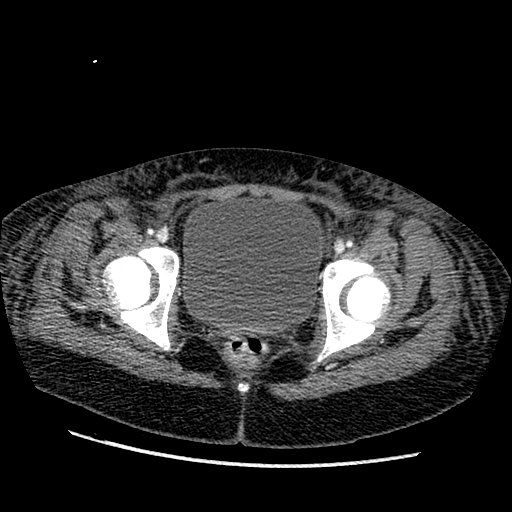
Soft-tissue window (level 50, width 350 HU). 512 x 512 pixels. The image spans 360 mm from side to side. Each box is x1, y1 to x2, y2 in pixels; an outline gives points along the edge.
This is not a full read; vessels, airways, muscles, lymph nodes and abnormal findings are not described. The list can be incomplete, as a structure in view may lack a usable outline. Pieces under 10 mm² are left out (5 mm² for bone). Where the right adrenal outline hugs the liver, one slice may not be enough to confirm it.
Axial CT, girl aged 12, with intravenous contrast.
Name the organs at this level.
Right femoral head, urinary bladder, rectum and left femoral head.
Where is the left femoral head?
At x1=348 y1=276 x2=389 y2=321.
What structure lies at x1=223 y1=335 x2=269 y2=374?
Rectum.
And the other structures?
- Right femoral head: x1=103 y1=256 x2=150 y2=309
- Urinary bladder: outline [237, 198, 299, 203, 314, 216, 321, 228, 323, 248, 315, 278, 315, 301, 307, 316, 294, 327, 277, 332, 217, 329, 199, 321, 186, 305, 183, 295, 183, 240, 188, 217, 194, 208, 202, 204]
- Other bones: outline [155, 246, 172, 251, 178, 259, 176, 283, 167, 313, 166, 325, 169, 341, 167, 349, 135, 330, 124, 322, 120, 316, 125, 310, 149, 305, 158, 296, 159, 274, 139, 254, 143, 249]; outline [343, 259, 366, 263, 371, 266, 372, 271, 367, 275, 356, 276, 343, 285, 338, 296, 339, 308, 347, 316, 354, 316, 372, 324, 374, 330, 361, 341, 326, 355, 324, 352, 322, 353, 327, 334, 327, 320, 322, 293, 323, 273, 328, 265]
- Skin surface: outline [228, 147, 298, 152, 372, 172, 439, 206, 471, 229, 494, 252, 510, 274, 510, 295, 487, 363, 462, 402, 423, 423, 348, 445, 317, 449, 259, 449, 194, 443, 153, 435, 100, 417, 53, 397, 37, 386, 18, 349, 1, 296, 1, 221, 25, 201, 55, 188, 171, 154]